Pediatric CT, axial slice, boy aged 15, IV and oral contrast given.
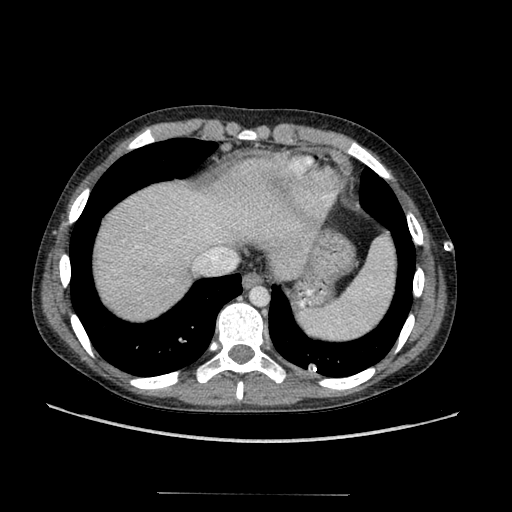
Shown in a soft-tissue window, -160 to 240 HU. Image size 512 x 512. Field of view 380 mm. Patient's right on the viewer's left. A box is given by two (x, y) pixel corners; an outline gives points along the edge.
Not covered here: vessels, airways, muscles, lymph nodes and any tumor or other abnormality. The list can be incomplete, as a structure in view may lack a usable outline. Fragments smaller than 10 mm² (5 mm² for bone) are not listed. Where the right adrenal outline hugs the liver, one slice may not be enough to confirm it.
Outlined structures:
- Right lung: outline (174, 138) (213, 142) (216, 147) (185, 176) (148, 183) (128, 193) (101, 216) (91, 245) (89, 266) (97, 299) (118, 320) (127, 324) (146, 324) (168, 313) (199, 280) (237, 274) (241, 279) (241, 292) (219, 308) (213, 334) (196, 359) (166, 373) (135, 375) (100, 354) (74, 308) (70, 291) (70, 240) (94, 187) (116, 161) (149, 144) with a hole (180, 335) (188, 341) (185, 344) (177, 341)
- Liver: outline (246, 158) (258, 159) (271, 178) (292, 190) (329, 190) (334, 195) (301, 272) (290, 279) (275, 280) (270, 275) (267, 256) (258, 245) (219, 242) (194, 259) (190, 266) (192, 283) (161, 313) (133, 321) (109, 309) (98, 293) (92, 259) (98, 230) (107, 214) (129, 196) (152, 184) (182, 180) (208, 186)
- Spinal canal: (227, 344)-(254, 364)
- Esophagus: (242, 272)-(262, 289)
- Left lung: outline (367, 168) (391, 189) (405, 217) (415, 252) (411, 303) (393, 344) (378, 361) (349, 375) (325, 375) (313, 361) (302, 367) (287, 359) (274, 345) (268, 318) (272, 292) (274, 287) (280, 290) (293, 322) (314, 342) (346, 344) (363, 338) (380, 325) (396, 293) (398, 251) (390, 230) (360, 202) (360, 179)
- Heart: (289, 155)-(340, 192)
- Stomach: outline (326, 227) (339, 231) (354, 245) (356, 248) (355, 263) (350, 271) (336, 280) (336, 293) (330, 301) (310, 307) (299, 307) (292, 297) (293, 289) (305, 269) (317, 236)
- Spleen: outline (386, 234) (393, 244) (395, 279) (390, 301) (376, 324) (358, 337) (340, 341) (320, 339) (303, 329) (296, 315) (306, 310) (323, 308) (340, 298) (364, 267) (373, 242) (380, 235)
- Skeleton: (59, 255)-(70, 286); outline (85, 190) (88, 190) (85, 204) (78, 217) (71, 222) (69, 220) (69, 213) (71, 207) (76, 199); outline (73, 315) (76, 316) (87, 336) (92, 353) (91, 355) (82, 345) (72, 327) (71, 317); outline (147, 130) (149, 130) (153, 138) (153, 141) (131, 148) (129, 146) (130, 144) (138, 136); (131, 372)-(177, 389); outline (238, 303) (250, 306) (259, 314) (262, 322) (262, 342) (259, 349) (282, 370) (281, 373) (284, 376) (280, 382) (276, 382) (258, 370) (241, 372) (230, 369) (220, 371) (202, 383) (198, 380) (198, 371) (222, 350) (223, 345) (219, 339) (218, 326) (221, 313) (228, 306) with a hole (237, 343) (249, 345) (255, 352) (255, 355) (244, 364) (236, 363) (227, 354) (228, 350); (211, 343)-(216, 349); (236, 382)-(243, 398); (239, 131)-(255, 139); outline (371, 368) (374, 370) (373, 374) (365, 381) (351, 388) (334, 389) (323, 386) (320, 383) (325, 379) (347, 378); outline (352, 144) (356, 144) (373, 157) (383, 167) (389, 176) (384, 177) (380, 175) (360, 159) (349, 153) (348, 150); outline (411, 315) (414, 319) (413, 327) (406, 340) (401, 347) (396, 351) (402, 328) (409, 316); outline (410, 214) (415, 218) (422, 231) (421, 243) (417, 243) (410, 232) (408, 226) (408, 216); (413, 269)-(424, 296)
- Outer skin contour: outline (200, 104) (287, 108) (343, 118) (379, 136) (409, 164) (435, 207) (455, 258) (457, 290) (453, 320) (441, 351) (426, 369) (382, 395) (337, 409) (305, 413) (185, 413) (146, 407) (122, 399) (79, 374) (48, 346) (34, 319) (32, 280) (44, 232) (72, 174) (97, 144) (127, 122) (156, 110)